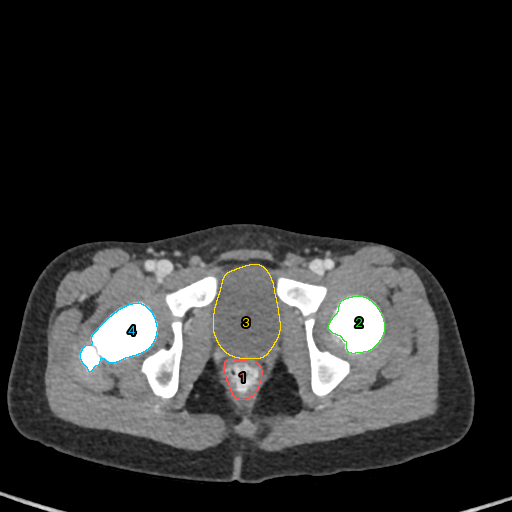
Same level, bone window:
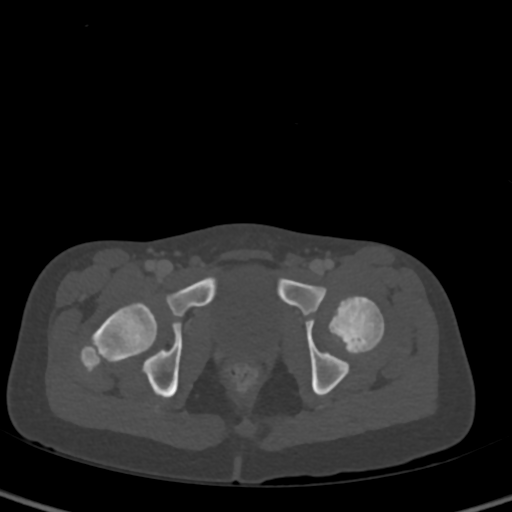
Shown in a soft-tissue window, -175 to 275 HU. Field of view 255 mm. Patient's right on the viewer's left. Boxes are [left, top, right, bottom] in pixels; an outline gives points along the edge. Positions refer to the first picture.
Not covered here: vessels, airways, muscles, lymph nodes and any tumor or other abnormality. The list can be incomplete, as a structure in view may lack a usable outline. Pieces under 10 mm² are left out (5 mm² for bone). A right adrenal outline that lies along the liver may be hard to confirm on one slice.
Transverse CT slice, boy, 5 years old, contrast given.
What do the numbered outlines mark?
1: rectum
2: left femoral head
3: urinary bladder
4: right proximal femur
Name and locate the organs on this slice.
- Right proximal femur: outline 138,302 145,305 155,318 157,331 151,346 141,353 116,362 108,362 101,358 99,364 89,372 80,359 82,348 92,343 92,334 109,316 128,304
- Urinary bladder: outline 249,264 259,264 269,273 280,321 276,341 268,353 260,358 229,355 220,347 213,332 214,307 224,275
- Rectum: outline 227,359 255,361 260,365 262,370 261,379 257,390 252,396 246,399 238,399 232,394 224,372 224,362
- Left femoral head: outline 352,296 363,296 371,300 383,317 383,335 379,342 368,351 348,352 346,342 339,335 332,333 328,329 328,324 337,312 340,301
- Other bones: outline 175,321 181,323 182,337 182,349 178,370 178,385 175,393 171,397 163,398 153,391 147,376 142,371 142,366 148,357 161,349 167,351 172,347 174,342 172,324; outline 209,276 213,277 216,280 215,295 212,300 204,306 189,307 181,316 175,316 166,301 166,296; outline 280,278 287,278 314,286 322,286 326,289 326,293 317,309 314,312 304,315 298,307 294,305 289,305 284,302 278,295 277,286 278,280; outline 311,318 314,321 312,327 312,338 317,349 320,352 328,352 349,364 348,373 329,392 322,396 316,394 311,387 311,363 305,325 306,320
- Skin surface: outline 227,224 258,224 305,234 374,242 404,252 427,268 449,301 471,373 473,415 465,434 441,451 392,467 316,477 287,477 252,485 193,483 126,473 71,459 25,437 10,417 7,385 24,309 36,280 47,265 66,250 90,242 158,240